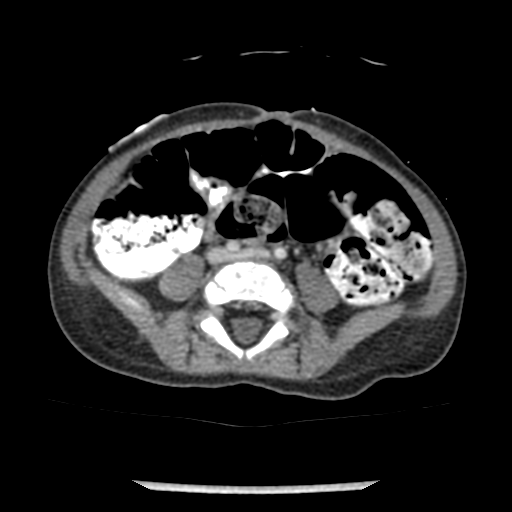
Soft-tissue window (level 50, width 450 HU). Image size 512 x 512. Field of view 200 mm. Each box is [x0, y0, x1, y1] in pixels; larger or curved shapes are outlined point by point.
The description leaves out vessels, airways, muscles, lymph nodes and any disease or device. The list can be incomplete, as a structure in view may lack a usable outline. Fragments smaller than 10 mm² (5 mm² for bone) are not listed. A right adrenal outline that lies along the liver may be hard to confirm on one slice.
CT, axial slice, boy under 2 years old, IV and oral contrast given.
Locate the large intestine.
Outline 230,126 248,127 254,131 263,166 271,172 302,173 338,151 363,156 388,171 419,207 431,233 434,257 426,277 410,284 387,303 347,303 330,283 316,249 308,244 289,240 279,244 247,245 219,240 212,232 212,223 233,190 216,177 202,178 194,173 191,174 191,184 208,207 196,247 175,259 158,275 147,279 124,279 107,270 93,251 91,224 98,202 126,166 143,150 166,138; about 54.8 cm² on this slice.
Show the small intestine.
Outline 193,177 198,179 212,178 224,183 229,188 229,193 227,197 211,217 209,227 206,226 206,223 210,214 210,205 208,200 195,187; outline 267,118 286,121 306,130 325,142 329,146 328,151 311,166 303,170 275,171 269,169 264,163 259,137 254,127 257,122; about 5.5 cm² on this slice.
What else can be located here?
- Skeleton: outline 210,315 213,316 219,322 232,343 243,352 241,357 238,357 202,329 200,323; outline 236,262 263,264 276,272 284,287 292,296 291,304 284,313 281,314 264,301 256,299 231,299 214,305 208,301 205,295 205,288 208,283 213,281 217,273 225,266; outline 280,319 283,321 283,324 288,331 287,334 282,338 277,339 271,345 264,350 256,353 251,358 248,358 246,352 256,346
- Outer skin contour: outline 223,102 243,104 273,116 316,111 341,118 378,140 435,195 457,232 465,261 465,293 457,331 449,349 435,365 415,375 381,382 352,397 319,400 252,386 189,388 151,383 98,365 69,341 54,315 47,276 52,233 66,201 100,158 133,130 177,110